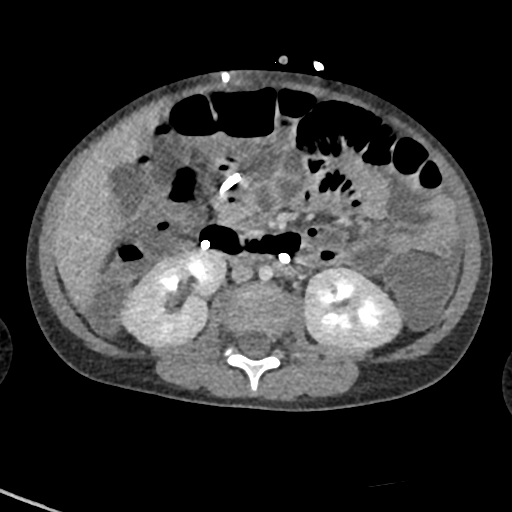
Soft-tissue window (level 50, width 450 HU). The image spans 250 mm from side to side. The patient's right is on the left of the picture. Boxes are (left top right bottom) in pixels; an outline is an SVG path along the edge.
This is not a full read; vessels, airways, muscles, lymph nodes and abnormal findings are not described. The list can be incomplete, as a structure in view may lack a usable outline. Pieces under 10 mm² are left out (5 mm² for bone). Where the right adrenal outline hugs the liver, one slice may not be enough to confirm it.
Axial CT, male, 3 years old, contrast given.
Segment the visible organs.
- Vertebral canal: outline M248 331H259L267 336L269 340V349L264 356L258 358L250 357L241 350L239 344L240 336Z
- Liver: outline M156 108L159 115L150 129L146 147L131 161H114L105 171L107 198L121 221V227L97 270L89 303L82 312L62 279L55 253L56 231L64 198L83 165L109 136L130 120Z; area 19.1 cm²
- Gallbladder: outline M116 162H125L134 166L141 173L147 184V202L138 214L131 217H123L119 215L114 210L110 200L107 187V172L110 166Z; area 4.4 cm²
- Duodenum: outline M213 221L227 224L243 235L286 229L298 231L303 240L300 272L292 277H285L266 261L230 258L216 251L197 249L194 245L196 232L204 224Z; area 8.4 cm²
- Small bowel: outline M325 98H340L367 107L393 122L402 132L418 139L429 150L442 170L444 190L456 204L463 239L459 262L419 249L401 247L390 252L372 274L344 263L315 266L304 256V233L308 225L333 226L353 241L361 237L374 221L361 215H334L289 207H281L266 223L251 228H241L215 217L202 190L206 164L214 157L232 152L246 153L271 143L278 134L282 118L299 120Z; area 65.1 cm²
- Large bowel: outline M268 85L307 90L317 100L299 118L281 116L275 136L248 151L232 150L218 155L196 150L191 153L190 160L200 173L197 188L207 209L205 219L193 233V247L172 253L148 269L121 303L119 333L113 337L98 334L88 322L86 312L100 269L124 222L140 215L149 203L148 180L134 160L148 147L152 129L163 109L172 101L196 92Z; outline M403 249L451 260L457 268L453 288L440 313L421 331H414L406 324L396 297L380 274L386 259Z; area 52.8 cm²
- Right kidney: outline M185 252L219 255L226 265L225 275L218 289L203 297L207 318L196 335L177 345H148L126 328L122 320L124 303L157 264Z; area 16.4 cm²
- Left kidney: outline M331 268L350 269L363 275L389 298L401 318V325L391 339L374 347L341 348L325 344L312 336L304 317L306 291L314 275Z; area 14.6 cm²
- Bone: outline M235 354L241 355L250 360H261L272 356L275 357L279 363L277 366L263 371L258 378L257 385L253 388L250 383V378L246 371L241 367L229 363V357Z
- Body surface (skin): (1 326 11 375); outline M220 70L303 73L354 86L410 116L459 165L477 195L487 222L491 240V282L481 320L469 346L440 379L403 397L344 409H244L179 401L102 383L73 369L52 348L34 314L26 281L30 225L50 177L64 157L95 126L125 104L165 84Z